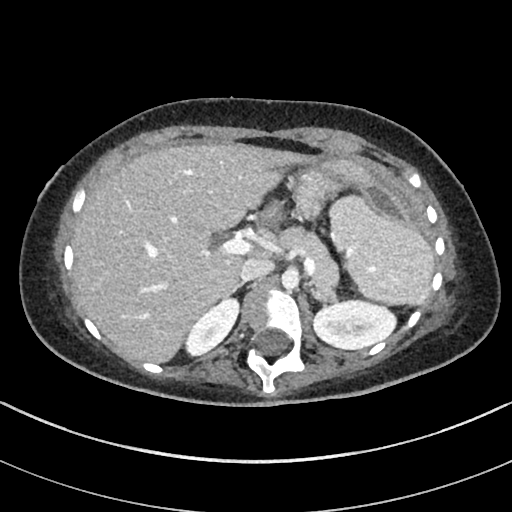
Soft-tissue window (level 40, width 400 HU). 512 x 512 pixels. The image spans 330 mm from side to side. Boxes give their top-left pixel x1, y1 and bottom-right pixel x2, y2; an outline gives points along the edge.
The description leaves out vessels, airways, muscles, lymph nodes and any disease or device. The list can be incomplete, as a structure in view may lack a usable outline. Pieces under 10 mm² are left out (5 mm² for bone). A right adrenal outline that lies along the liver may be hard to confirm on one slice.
Pediatric CT, axial slice, male aged 13, contrast given.
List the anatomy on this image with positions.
The spinal canal is at outline [266, 329, 279, 330, 287, 338, 286, 348, 276, 355, 262, 354, 256, 348, 256, 336, 261, 331]. Liver at outline [218, 145, 277, 150, 311, 157, 279, 167, 276, 170, 283, 174, 282, 178, 249, 207, 240, 220, 208, 233, 208, 249, 211, 251, 241, 256, 252, 245, 257, 245, 264, 254, 245, 260, 235, 282, 191, 324, 171, 357, 161, 362, 141, 359, 113, 342, 80, 302, 74, 278, 74, 240, 78, 221, 99, 187, 127, 162, 166, 148]; outline [336, 159, 348, 160, 361, 166, 371, 175, 372, 180, 369, 182, 364, 182, 352, 179, 332, 171, 320, 164, 321, 162, 327, 160]. Spleen: outline [347, 196, 359, 198, 375, 213, 412, 229, 425, 240, 431, 251, 432, 267, 428, 293, 422, 302, 388, 303, 370, 299, 360, 292, 348, 271, 346, 252, 336, 249, 329, 218, 332, 205]. The stomach is at outline [272, 198, 275, 198, 283, 203, 286, 209, 286, 216, 284, 220, 278, 225, 264, 225, 260, 222, 260, 213, 267, 202]; outline [308, 167, 320, 167, 328, 170, 340, 178, 346, 185, 343, 189, 338, 190, 331, 195, 324, 204, 322, 212, 315, 219, 307, 219, 303, 216, 296, 204, 293, 193, 296, 176, 300, 171]. Pancreas at outline [292, 226, 300, 226, 307, 231, 313, 231, 337, 264, 338, 281, 333, 288, 336, 294, 334, 297, 321, 294, 316, 290, 313, 280, 313, 274, 316, 267, 314, 261, 308, 256, 304, 249, 299, 247, 286, 249, 275, 242, 274, 239, 277, 234]. The right adrenal gland is at outline [241, 281, 244, 282, 236, 290, 230, 295, 222, 298]. Left adrenal gland at x1=311 y1=288 x2=336 y2=302. Right kidney at outline [228, 298, 235, 298, 239, 306, 238, 314, 231, 328, 224, 338, 214, 347, 203, 353, 191, 355, 186, 349, 186, 340, 191, 328, 207, 311]. The left kidney is at outline [347, 300, 369, 302, 388, 309, 395, 316, 395, 327, 382, 340, 362, 348, 343, 349, 327, 343, 314, 331, 314, 317, 320, 310]. Bones: x1=64 y1=246 x2=72 y2=268; x1=73 y1=191 x2=84 y2=211; x1=85 y1=319 x2=100 y2=338; x1=144 y1=363 x2=161 y2=372; outline [271, 290, 277, 290, 288, 295, 297, 308, 301, 330, 299, 338, 299, 359, 303, 365, 303, 369, 300, 371, 284, 371, 278, 374, 272, 380, 273, 391, 266, 392, 264, 391, 263, 380, 248, 363, 250, 351, 253, 350, 256, 355, 260, 356, 268, 365, 272, 366, 279, 359, 285, 357, 293, 349, 295, 343, 281, 328, 268, 325, 271, 318, 267, 303, 272, 295, 270, 293]; x1=370 y1=342 x2=384 y2=354; x1=408 y1=312 x2=419 y2=326; x1=410 y1=174 x2=419 y2=186; x1=427 y1=206 x2=436 y2=222; x1=432 y1=273 x2=441 y2=289; x1=435 y1=238 x2=443 y2=254. Skin surface at outline [194, 98, 264, 98, 343, 104, 383, 116, 418, 136, 448, 166, 465, 189, 493, 250, 501, 298, 496, 319, 484, 338, 466, 354, 443, 367, 372, 393, 263, 408, 207, 405, 135, 391, 94, 377, 51, 351, 36, 335, 26, 317, 18, 280, 22, 240, 40, 192, 66, 161, 110, 128, 150, 108].